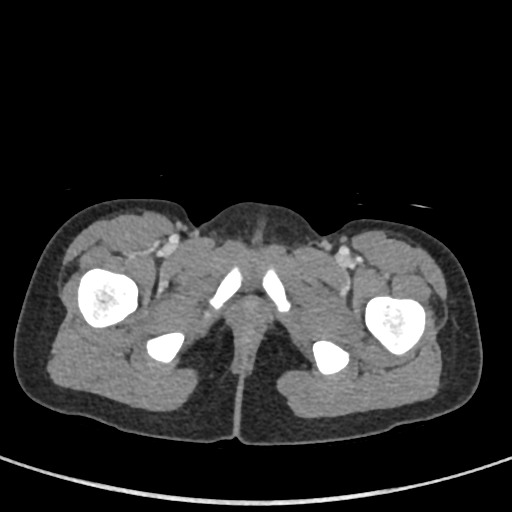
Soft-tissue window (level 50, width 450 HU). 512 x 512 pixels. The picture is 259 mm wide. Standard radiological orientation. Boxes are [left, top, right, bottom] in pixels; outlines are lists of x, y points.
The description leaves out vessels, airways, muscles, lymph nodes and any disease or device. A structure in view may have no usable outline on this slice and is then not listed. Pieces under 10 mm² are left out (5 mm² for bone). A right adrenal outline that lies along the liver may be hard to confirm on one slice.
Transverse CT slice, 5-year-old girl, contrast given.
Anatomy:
- Right proximal femur: outline 95,268 124,274 133,280 138,289 136,309 122,320 100,328 96,328 86,321 77,302 77,290 81,277 88,270
- Left proximal femur: outline 382,295 415,300 425,310 426,326 422,335 413,346 400,355 389,351 366,326 365,308 367,302 373,297
- Other bones: [147, 332, 183, 361]; outline 234,269 236,269 239,272 241,278 238,288 220,306 213,306 211,300 215,295 218,287 225,277; outline 270,270 275,273 283,287 285,297 289,304 288,309 285,311 281,311 278,308 264,288 263,280 266,273; [313, 341, 347, 373]
- Skin surface: outline 131,198 172,202 197,219 209,218 236,204 256,202 292,210 324,231 359,219 379,219 407,224 426,232 454,255 471,289 482,346 481,373 474,392 461,407 442,418 405,425 359,441 318,447 261,447 228,441 163,441 45,409 24,391 14,367 16,326 36,264 49,240 72,216 101,202